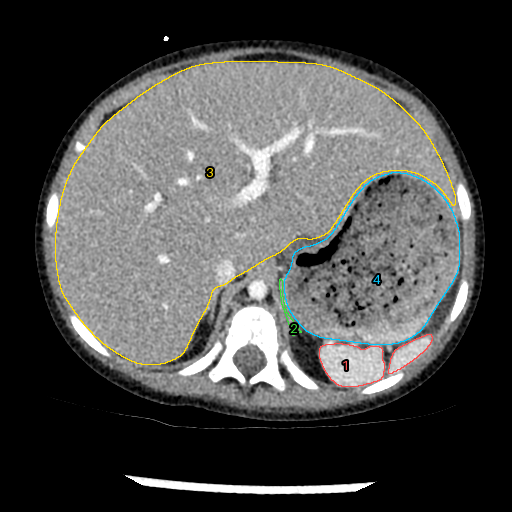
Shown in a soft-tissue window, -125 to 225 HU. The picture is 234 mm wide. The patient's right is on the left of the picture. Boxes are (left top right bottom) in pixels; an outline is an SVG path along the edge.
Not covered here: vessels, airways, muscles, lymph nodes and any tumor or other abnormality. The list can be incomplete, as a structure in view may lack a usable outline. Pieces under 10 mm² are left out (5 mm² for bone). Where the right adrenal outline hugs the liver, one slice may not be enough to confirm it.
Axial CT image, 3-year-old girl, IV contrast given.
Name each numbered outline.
1: spleen
2: left adrenal gland
3: liver
4: stomach
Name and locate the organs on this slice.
[{"structure": "liver", "location": ["outline M224 61L322 64L378 88L398 103L430 139L451 182L455 204L452 205L434 183L417 173L406 170L377 173L360 185L327 233L312 239L298 238L275 255L216 287L180 356L160 364L136 363L95 337L61 291L55 261V232L62 192L76 160L100 127L114 114L155 84L181 70Z"]},
{"structure": "spleen", "location": ["outline M334 343L349 344L361 349L369 346L381 347L384 362V371L381 379L358 386H341L336 384L325 372L319 358L320 346Z", "outline M426 334H431L432 336V340L427 348L416 358L400 369L392 373H388L390 358L394 350Z"]},
{"structure": "stomach", "location": ["outline M391 172L421 178L433 186L451 208L459 231V266L452 283L422 329L398 343H360L319 337L306 331L290 312L284 293V279L294 252L325 239L363 186Z"]},
{"structure": "right adrenal gland", "location": ["(208 296 217 325)"]},
{"structure": "left adrenal gland", "location": ["outline M280 278L282 280V295L286 311L301 331L297 332L294 335H292L291 333L281 304L279 289Z"]},
{"structure": "bones", "location": ["(46 195 58 226)", "outline M73 316L76 317L99 342L105 349L108 354L107 355L93 348L80 336L72 324L71 319Z", "outline M218 342L221 345V347L208 365L193 374L183 375L180 373L183 369L206 355Z", "outline M253 306L263 308L274 320L278 344L275 357L277 371L283 381V389H279L266 381L250 382L251 378L266 366L267 359L264 352L249 340L237 349L232 356L234 365L244 377L243 382L230 375L214 381L209 375L226 350V338L233 317L243 308Z", "outline M284 352L287 353V355L294 365L317 386L315 389L304 387L294 379L287 365L282 359V354Z", "(363 373 402 393)", "(450 282 467 320)", "(457 185 470 218)"]},
{"structure": "skin surface", "location": ["outline M240 39H283L322 44L363 56L400 75L418 88L444 117L477 186L485 249L481 288L469 323L453 351L430 377L405 395L371 411L319 421H260L144 399L101 376L73 351L56 326L44 298L35 253L38 202L54 154L77 117L113 83L163 54L199 44Z"]}]